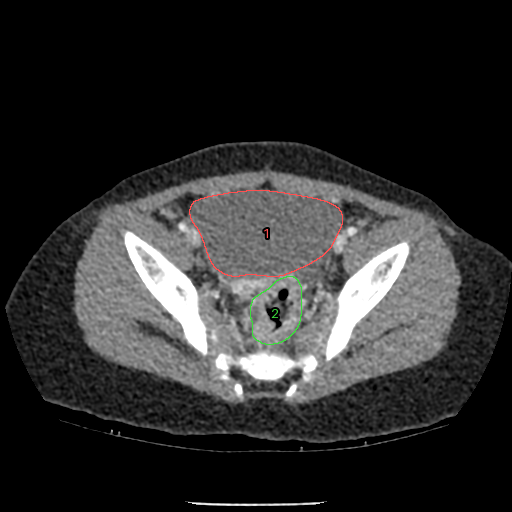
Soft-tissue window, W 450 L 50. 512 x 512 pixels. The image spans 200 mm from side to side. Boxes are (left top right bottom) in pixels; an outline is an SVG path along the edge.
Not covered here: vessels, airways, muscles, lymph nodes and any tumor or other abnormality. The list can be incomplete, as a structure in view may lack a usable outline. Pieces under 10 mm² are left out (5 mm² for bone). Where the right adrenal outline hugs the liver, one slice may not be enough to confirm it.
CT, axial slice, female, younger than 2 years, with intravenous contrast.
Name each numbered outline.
1: urinary bladder
2: rectum
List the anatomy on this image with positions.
The urinary bladder is at outline M246 190L307 196L338 207L342 224L331 247L311 263L279 276H231L216 269L190 218V206L200 198Z. Rectum: outline M286 276L295 277L301 286L299 324L295 331L285 340L273 344L261 343L252 335L250 318L252 299L276 280Z. The uterus and cervix are at (226 277 269 298). Bones: outline M127 232H131L157 250L184 274L195 288L198 314L206 329L207 352L205 354L187 340L182 325L142 281L124 242Z; (215 353 231 371); (234 384 242 395); outline M263 352L268 355L273 354L289 359L296 363L303 358L312 355L315 358L317 364L315 368L309 373V378L307 380L304 378V376L307 374L303 369V364H296L292 366L281 376L275 379H261L254 377L237 362L242 357L247 358L250 355Z; (286 384 296 396); outline M402 242L407 244L408 254L398 276L384 296L354 325L345 347L328 360L325 352L327 341L338 314V297L346 282L371 259Z. The skin surface is at outline M267 140L316 146L414 190L435 203L463 228L510 256L506 302H510V306L487 363L459 408L445 419L420 429L346 442L299 443L238 436L167 435L74 411L44 395L28 371L16 343L7 302L22 270L46 238L76 211L138 172L217 144Z.